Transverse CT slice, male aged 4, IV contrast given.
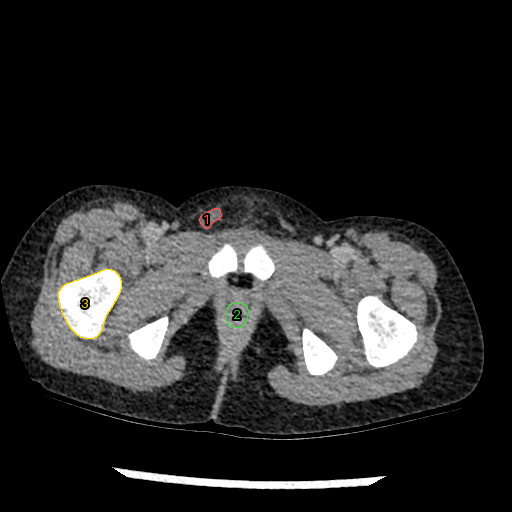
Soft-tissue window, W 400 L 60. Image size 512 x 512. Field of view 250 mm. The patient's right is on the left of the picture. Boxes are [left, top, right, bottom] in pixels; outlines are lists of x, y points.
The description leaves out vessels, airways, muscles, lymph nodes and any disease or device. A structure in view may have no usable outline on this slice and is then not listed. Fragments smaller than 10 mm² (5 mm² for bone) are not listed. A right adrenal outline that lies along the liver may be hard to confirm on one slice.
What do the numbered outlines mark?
1: gonad (testis)
2: rectum
3: right proximal femur
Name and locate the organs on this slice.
Right proximal femur: outline 104,269 114,270 119,275 121,280 120,292 105,317 100,333 94,338 80,337 70,328 62,314 58,302 58,291 66,283. Gonad (testis): [199, 208, 221, 228]. Rectum at outline 231,303 242,303 247,306 247,318 244,324 240,327 231,326 226,321 226,308. The prostate is at [227, 286, 251, 302]. Left proximal femur at outline 372,295 411,321 417,331 415,343 408,353 398,361 383,367 374,367 367,361 363,337 357,324 357,307 360,300. Other bones: outline 163,317 166,317 168,319 168,324 160,348 155,357 146,359 132,349 129,335 132,332; outline 227,244 233,249 236,254 237,267 233,271 228,271 219,277 215,277 209,272 208,264 212,257; outline 257,246 261,246 263,248 274,265 274,270 271,275 265,279 260,279 252,272 244,270 244,259 247,253 252,248; outline 305,329 309,330 319,338 337,356 337,359 333,366 323,374 315,375 310,373 305,364 302,343 302,333. The skin surface is at outline 96,185 131,188 171,201 219,187 255,187 284,194 327,218 383,216 425,228 449,252 473,302 483,340 483,363 477,381 464,397 449,405 364,426 299,435 260,434 210,424 147,421 92,407 46,389 32,376 18,349 1,300 1,272 26,231 49,205 73,190.